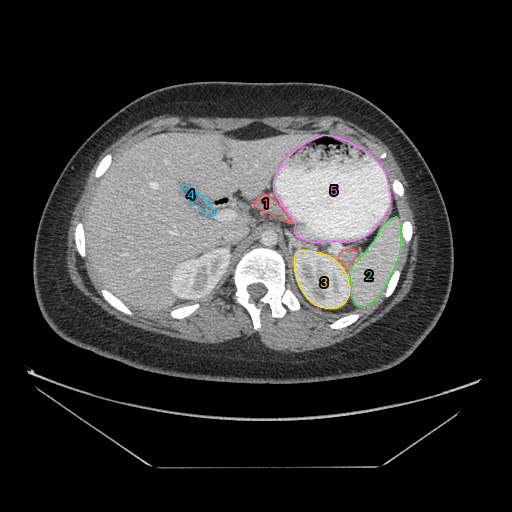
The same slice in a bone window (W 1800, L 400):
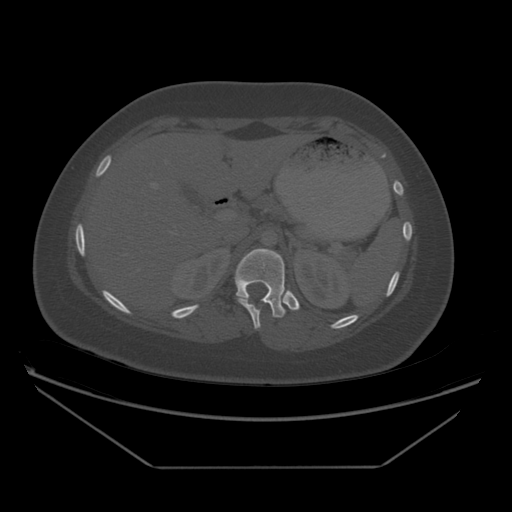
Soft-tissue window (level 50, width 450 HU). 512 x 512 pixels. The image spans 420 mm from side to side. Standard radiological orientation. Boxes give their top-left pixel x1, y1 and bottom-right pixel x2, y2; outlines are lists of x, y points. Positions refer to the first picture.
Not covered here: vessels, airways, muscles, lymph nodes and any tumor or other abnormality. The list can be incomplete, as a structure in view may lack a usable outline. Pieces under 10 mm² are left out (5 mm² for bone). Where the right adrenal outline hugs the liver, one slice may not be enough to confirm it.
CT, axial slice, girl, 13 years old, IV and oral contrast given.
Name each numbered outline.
1: pancreas
2: spleen
3: left kidney
4: gallbladder
5: stomach
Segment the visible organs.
Vertebral canal at x1=248 y1=282 x2=266 y2=297. Liver: outline [163, 133, 209, 134, 241, 141, 292, 134, 316, 135, 295, 146, 280, 162, 263, 190, 252, 199, 246, 198, 239, 189, 208, 199, 187, 182, 179, 186, 184, 200, 204, 218, 212, 219, 218, 213, 242, 210, 249, 224, 230, 231, 222, 244, 178, 262, 172, 268, 168, 282, 175, 302, 160, 311, 141, 312, 115, 297, 98, 277, 88, 252, 85, 222, 94, 194, 116, 159, 138, 142]; area 144.3 cm². Gallbladder at outline [185, 184, 193, 188, 208, 202, 214, 210, 214, 214, 212, 216, 205, 214, 198, 206, 193, 204, 185, 196, 181, 187]; area 3.0 cm². Spleen: outline [395, 216, 399, 219, 400, 224, 400, 249, 395, 266, 379, 295, 369, 304, 363, 307, 358, 306, 354, 303, 351, 295, 349, 269, 368, 248, 382, 225]; area 18.5 cm². Stomach at outline [321, 135, 342, 138, 367, 151, 382, 167, 387, 179, 390, 204, 386, 213, 370, 233, 354, 241, 313, 242, 298, 237, 294, 233, 295, 222, 273, 190, 274, 177, 285, 159, 296, 148]; area 64.7 cm². Pancreas: outline [263, 193, 267, 194, 278, 203, 289, 218, 290, 222, 283, 221, 254, 206, 254, 202]; x1=338 y1=249 x2=357 y2=267; area 5.2 cm². Duodenum: x1=212 y1=195 x2=236 y2=208; area 1.8 cm². The left adrenal is at outline [284, 229, 287, 229, 298, 241, 311, 244, 316, 246, 317, 248, 315, 249, 307, 247, 293, 247, 290, 252, 288, 246, 288, 239, 284, 232]; area 1.9 cm². The right kidney is at x1=170 y1=247 x2=230 y2=299; area 14.1 cm². The left kidney is at x1=294 y1=250 x2=349 y2=308; area 16.8 cm². Bone: x1=75 y1=224 x2=85 y2=255; outline [107, 155, 111, 157, 111, 162, 107, 169, 101, 175, 97, 176, 95, 174, 97, 167]; outline [103, 290, 109, 292, 121, 302, 130, 311, 130, 313, 126, 313, 113, 306, 104, 297, 102, 293]; outline [194, 304, 197, 304, 198, 306, 189, 315, 185, 317, 175, 318, 171, 314, 175, 309, 179, 307]; outline [256, 248, 267, 248, 281, 256, 284, 264, 284, 288, 289, 290, 299, 303, 298, 309, 291, 310, 283, 302, 281, 305, 285, 313, 281, 317, 274, 317, 270, 305, 261, 300, 268, 291, 266, 286, 260, 281, 248, 284, 246, 286, 246, 291, 249, 294, 248, 302, 253, 304, 260, 312, 260, 326, 258, 328, 254, 328, 250, 313, 237, 299, 237, 287, 234, 279, 239, 262, 247, 253]; outline [351, 314, 356, 314, 358, 316, 354, 322, 342, 328, 331, 327, 331, 325, 340, 318]; outline [395, 271, 399, 272, 397, 283, 393, 291, 387, 296, 385, 294, 387, 290, 387, 285]; x1=392 y1=180 x2=403 y2=195; x1=401 y1=221 x2=412 y2=240. The body surface (skin) is at outline [191, 82, 311, 82, 336, 86, 371, 102, 410, 139, 429, 168, 445, 205, 453, 242, 453, 275, 447, 301, 437, 322, 404, 360, 372, 375, 322, 383, 213, 383, 156, 375, 101, 357, 65, 340, 48, 324, 34, 288, 34, 245, 42, 213, 62, 171, 88, 137, 119, 110, 155, 90].